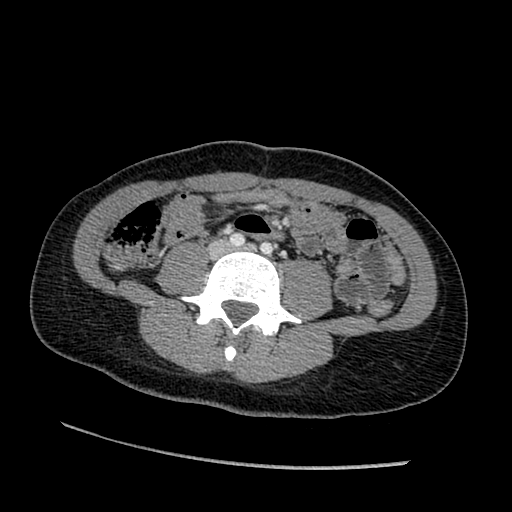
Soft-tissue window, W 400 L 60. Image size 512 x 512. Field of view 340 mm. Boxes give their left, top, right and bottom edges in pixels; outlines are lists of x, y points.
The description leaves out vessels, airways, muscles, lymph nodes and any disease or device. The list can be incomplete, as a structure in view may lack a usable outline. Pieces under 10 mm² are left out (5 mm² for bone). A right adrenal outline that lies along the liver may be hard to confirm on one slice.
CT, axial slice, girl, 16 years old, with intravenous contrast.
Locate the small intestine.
At left=162, top=193, right=208, bottom=246; left=233, top=212, right=285, bottom=240; outline (292, 209) (309, 217) (321, 216) (331, 209) (349, 219) (366, 217) (372, 220) (379, 233) (387, 265) (387, 293) (380, 299) (356, 305) (339, 299) (333, 286) (337, 275) (336, 265) (341, 255) (328, 250) (312, 255) (303, 252) (291, 233).
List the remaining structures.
Large intestine: outline (150, 200) (156, 201) (161, 210) (158, 263) (142, 269) (111, 270) (104, 263) (101, 255) (106, 237) (125, 213) (136, 205); outline (262, 188) (274, 188) (283, 190) (297, 200) (322, 204) (326, 207) (325, 211) (318, 215) (309, 215) (295, 207) (286, 199) (224, 203) (215, 201) (210, 198) (210, 196) (214, 194); left=367, top=299, right=393, bottom=318; outline (387, 241) (390, 241) (399, 252) (405, 269) (406, 278) (400, 285) (395, 285) (390, 278) (390, 268) (384, 249) (384, 244)
Bones: outline (240, 251) (257, 254) (272, 264) (279, 279) (279, 304) (299, 319) (299, 323) (281, 321) (275, 332) (265, 335) (253, 324) (241, 328) (235, 334) (221, 318) (212, 318) (205, 324) (196, 321) (200, 307) (182, 298) (199, 295) (204, 290) (216, 262) (227, 254) with a hole (227, 299) (250, 301) (258, 306) (259, 311) (238, 328) (233, 328) (220, 305); left=225, top=346, right=236, bottom=360
Skin surface: outline (220, 140) (309, 148) (341, 156) (384, 179) (432, 224) (455, 258) (467, 304) (463, 356) (455, 375) (441, 391) (421, 403) (376, 415) (334, 419) (245, 417) (205, 405) (168, 401) (141, 393) (100, 371) (59, 355) (41, 341) (31, 320) (30, 290) (42, 242) (60, 210) (80, 192) (136, 162)